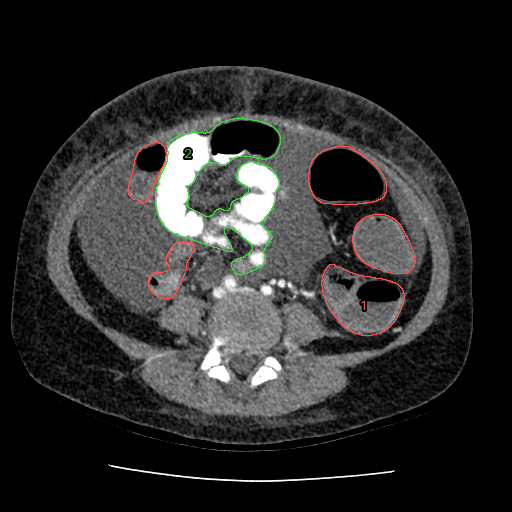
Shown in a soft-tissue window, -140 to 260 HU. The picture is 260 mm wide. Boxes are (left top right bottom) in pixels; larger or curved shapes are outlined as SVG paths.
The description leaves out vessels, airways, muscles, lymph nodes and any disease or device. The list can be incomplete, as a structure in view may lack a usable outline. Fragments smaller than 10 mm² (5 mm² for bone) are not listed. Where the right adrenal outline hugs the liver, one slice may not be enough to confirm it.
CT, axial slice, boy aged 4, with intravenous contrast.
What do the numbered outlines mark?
1: large intestine
2: small intestine
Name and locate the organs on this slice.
Small intestine: outline M233 118L258 120L273 126L280 135L276 153L266 159L238 156L225 165L207 163L188 186L186 204L206 216L218 208L227 210L233 200L248 191L236 178L242 164L254 161L274 171L279 187L273 206L262 221L272 236L263 251L265 261L260 267L243 274L235 273L231 262L247 254L252 247L238 233L229 227L224 229L231 251L176 235L162 224L155 204L156 186L167 160L169 141L183 133L208 132L220 122Z
Large intestine: outline M153 142H159L164 146L166 152L165 162L154 183L149 198L142 203L136 199H133L128 194V185L137 152L143 146Z; outline M182 241L192 244L195 248L186 263V270L181 283L172 297L168 299L158 297L150 290L148 286V278L153 272H162L169 269L166 262L168 251L173 244Z; outline M335 146L353 148L381 171L386 181V192L382 198L366 203L332 204L320 202L314 197L308 182L310 163L318 153Z; outline M329 264L359 275L397 283L403 290L404 299L395 321L384 331L372 335H361L344 327L329 309L322 292V275Z; outline M372 214L388 215L394 218L402 227L413 250L415 260L413 267L408 272L391 273L383 271L366 264L357 256L352 242L354 228L362 218Z
Bones: outline M216 338H219L221 341H223L216 347V349L220 354V362L218 365L223 366L228 373L229 379L227 381H223L217 377H211L208 374L209 369L208 368L205 370L201 367L205 357L214 346Z; outline M268 357L274 358L280 365V369L274 371L276 373V376L274 378L253 385L252 378L260 367L265 364L264 362Z
Skin surface: outline M222 65L279 70L362 96L414 131L448 171L461 196L469 222L473 320L465 362L450 386L433 400L405 413L334 435L269 445H225L180 437L94 411L47 389L28 370L12 330V293L22 222L34 187L48 162L94 111L130 88L171 72Z